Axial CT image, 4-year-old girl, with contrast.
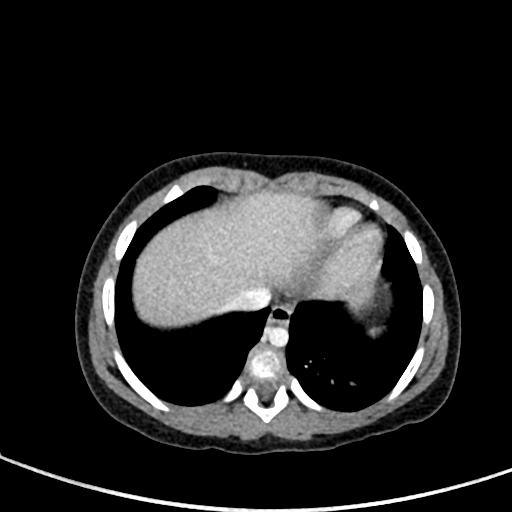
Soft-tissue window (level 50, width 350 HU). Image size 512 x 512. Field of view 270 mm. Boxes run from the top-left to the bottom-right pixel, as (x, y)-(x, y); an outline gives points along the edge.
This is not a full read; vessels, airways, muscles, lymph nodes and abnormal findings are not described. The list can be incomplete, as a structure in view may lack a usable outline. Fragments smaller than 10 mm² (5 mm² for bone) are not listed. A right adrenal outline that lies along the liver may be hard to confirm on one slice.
Anatomy:
The spinal canal is at (258, 386)-(274, 401). The right lung is at outline (199, 186) (212, 189) (213, 196) (204, 205) (184, 211) (158, 227) (133, 258) (127, 284) (130, 317) (152, 335) (177, 340) (200, 337) (214, 324) (231, 318) (265, 309) (268, 313) (259, 338) (248, 349) (243, 365) (227, 390) (212, 401) (186, 405) (157, 395) (128, 362) (116, 329) (116, 285) (126, 251) (140, 227) (167, 204). The left lung is at outline (390, 227) (402, 238) (421, 286) (421, 325) (417, 343) (399, 378) (383, 396) (353, 411) (333, 409) (313, 399) (288, 368) (286, 347) (290, 339) (290, 319) (302, 304) (335, 307) (364, 338) (374, 342) (383, 339) (391, 329) (396, 312) (393, 282) (383, 271). The heart is at outline (342, 205) (357, 210) (382, 231) (383, 249) (372, 270) (354, 291) (339, 299) (322, 299) (318, 295) (318, 289) (327, 255) (324, 226) (330, 215). Esophagus: (269, 305)-(289, 325). The liver is at outline (266, 192) (313, 197) (330, 205) (322, 226) (325, 255) (316, 296) (294, 297) (276, 294) (264, 287) (247, 287) (238, 294) (234, 308) (227, 313) (181, 328) (155, 329) (144, 325) (134, 311) (132, 280) (136, 260) (146, 244) (163, 228) (194, 210); outline (380, 262) (381, 265) (376, 278) (372, 307) (367, 314) (357, 315) (350, 308) (349, 300) (352, 295) (375, 270). The spleen is at (369, 326)-(381, 335). The skeleton is at outline (109, 279) (113, 282) (113, 316) (110, 322) (106, 320) (102, 304) (102, 292) (106, 281); outline (131, 223) (135, 224) (135, 230) (133, 235) (123, 254) (120, 257) (117, 257) (116, 244) (118, 239) (124, 229); outline (116, 355) (119, 355) (123, 359) (139, 381) (162, 403) (165, 407) (164, 409) (155, 407) (131, 386) (118, 366); (166, 186)-(181, 200); (228, 383)-(240, 399); outline (282, 387) (287, 395) (287, 402) (268, 421) (262, 419) (246, 404) (244, 400) (248, 391) (252, 390) (257, 397) (257, 403) (260, 407) (265, 409) (271, 408) (274, 405) (274, 399) (277, 392); (252, 359)-(271, 377); (292, 380)-(317, 408); (371, 202)-(377, 208); outline (419, 350) (422, 351) (422, 357) (417, 369) (403, 389) (395, 396) (392, 396) (392, 393) (398, 381) (406, 370) (414, 355); (405, 233)-(421, 261); (423, 287)-(433, 321). Outer skin contour: outline (221, 151) (314, 155) (351, 162) (393, 183) (419, 209) (449, 258) (461, 317) (460, 351) (453, 385) (433, 414) (388, 433) (327, 451) (237, 455) (184, 449) (153, 441) (126, 427) (101, 407) (82, 373) (75, 340) (78, 284) (90, 247) (117, 203) (145, 174) (177, 158).